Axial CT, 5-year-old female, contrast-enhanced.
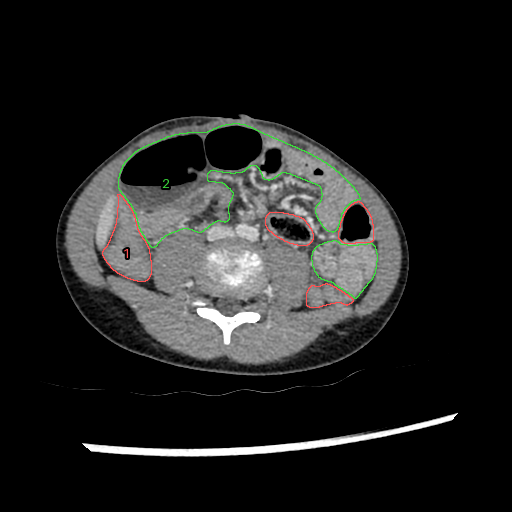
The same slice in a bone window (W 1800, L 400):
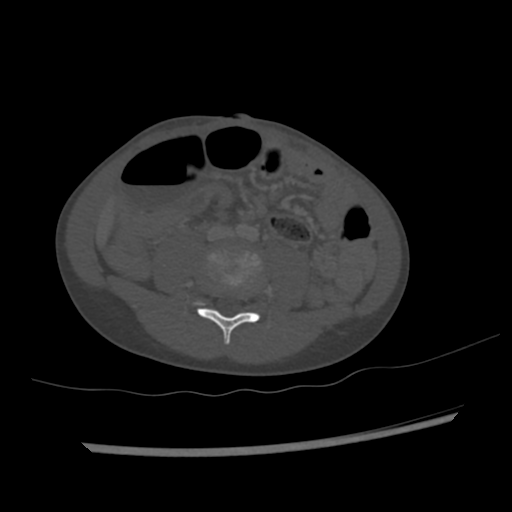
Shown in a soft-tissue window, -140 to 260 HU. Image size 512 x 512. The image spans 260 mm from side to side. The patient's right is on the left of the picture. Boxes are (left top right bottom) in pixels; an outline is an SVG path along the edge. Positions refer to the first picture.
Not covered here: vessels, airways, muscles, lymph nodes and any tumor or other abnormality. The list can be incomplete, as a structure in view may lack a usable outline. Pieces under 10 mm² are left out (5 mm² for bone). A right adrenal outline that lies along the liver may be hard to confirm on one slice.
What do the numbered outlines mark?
1: large intestine
2: small intestine
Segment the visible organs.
[{"structure": "liver", "location": ["(95 195 116 248)"]},
{"structure": "small intestine", "location": ["outline M232 123L245 124L316 156L354 187L360 199L352 201L344 209L335 231L326 230L316 216L315 207L322 195L318 185L285 172L272 179H264L259 169L251 165L242 172L211 170L207 174L209 181L222 182L233 192L227 221L218 220L201 232L183 228L166 235L156 246L149 245L140 231L136 214L118 188L124 162L138 149L167 136L206 132Z", "outline M332 240L348 245L372 243L375 246L377 253L375 273L356 298L332 282L321 279L314 271L311 260L312 251L319 244Z"]},
{"structure": "large intestine", "location": ["outline M117 194H120L131 208L137 228L149 248L151 274L145 281L133 280L117 273L110 267L102 255V251L107 245L116 223Z", "(265 212 313 245)", "(306 283 353 307)", "(338 201 373 243)"]},
{"structure": "bones", "location": ["(194 301 204 305)", "outline M198 308H211L217 310L222 315L227 317L234 316L237 313L243 311L256 312L259 314L260 317L255 322H244L236 326L231 331L229 343L226 344L224 343L223 332L220 327L215 322L200 316L196 311Z", "(208 253 228 266)", "outline M246 252H248L250 256L256 254L260 261L259 264L255 266L250 271L251 273H249L246 277L245 274L242 278L243 281L237 285H231L223 281L225 279L224 274L234 276L241 270V267L236 260L242 257Z"]},
{"structure": "skin surface", "location": ["outline M188 117L264 121L289 127L339 156L369 180L387 200L405 236L407 277L393 313L364 346L329 365L296 373H218L172 365L129 351L103 336L81 314L68 292L58 263L56 236L64 206L94 169L137 136L163 122Z"]}]